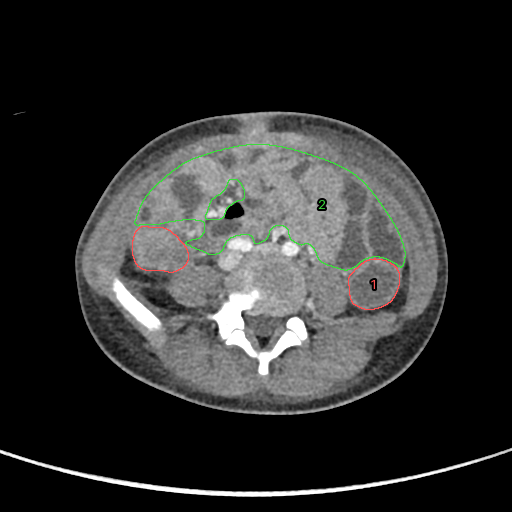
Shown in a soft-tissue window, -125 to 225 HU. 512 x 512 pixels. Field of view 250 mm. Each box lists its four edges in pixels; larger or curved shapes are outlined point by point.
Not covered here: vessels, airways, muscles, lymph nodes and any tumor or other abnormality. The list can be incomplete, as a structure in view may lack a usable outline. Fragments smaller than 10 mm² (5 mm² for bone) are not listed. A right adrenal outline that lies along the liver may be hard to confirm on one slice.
CT, axial slice, female, 5 years old, contrast given.
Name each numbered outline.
1: large intestine
2: small intestine
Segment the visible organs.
- Small intestine: outline (246, 144) (291, 148) (333, 162) (355, 174) (376, 196) (397, 228) (405, 251) (403, 265) (400, 267) (385, 258) (373, 256) (347, 270) (333, 267) (321, 262) (309, 244) (301, 245) (291, 240) (288, 230) (282, 225) (274, 226) (267, 238) (259, 243) (254, 243) (248, 234) (236, 235) (226, 241) (219, 253) (208, 254) (185, 243) (198, 238) (204, 231) (204, 223) (200, 220) (134, 223) (145, 196) (179, 165) (216, 150) with a hole (230, 179) (241, 184) (244, 197) (229, 205) (221, 218) (207, 219) (205, 215) (211, 200) (225, 189); 47.8 cm²
- Large intestine: left=132, top=226, right=188, bottom=272; left=348, top=258, right=399, bottom=309; 10.2 cm²
- Bones: outline (116, 280) (120, 282) (129, 293) (151, 312) (159, 321) (157, 327) (149, 328) (143, 324) (120, 302) (114, 290) (114, 283); outline (254, 290) (257, 291) (258, 297) (249, 308) (243, 309) (240, 315) (244, 323) (242, 330) (244, 336) (258, 355) (261, 352) (270, 352) (274, 348) (281, 336) (289, 329) (286, 324) (293, 317) (303, 322) (306, 332) (306, 337) (299, 344) (288, 346) (268, 361) (266, 374) (259, 372) (260, 361) (256, 356) (251, 356) (239, 345) (226, 343) (226, 340) (220, 334) (217, 321) (213, 318) (224, 304) (230, 300) (232, 294) (249, 294)
- Skin surface: outline (252, 111) (317, 114) (347, 122) (373, 135) (414, 173) (441, 226) (448, 277) (443, 307) (433, 333) (420, 354) (398, 377) (378, 390) (338, 407) (302, 414) (269, 415) (224, 411) (192, 403) (156, 389) (118, 367) (98, 346) (82, 314) (75, 277) (78, 241) (92, 210) (119, 169) (145, 144) (172, 128) (211, 116)